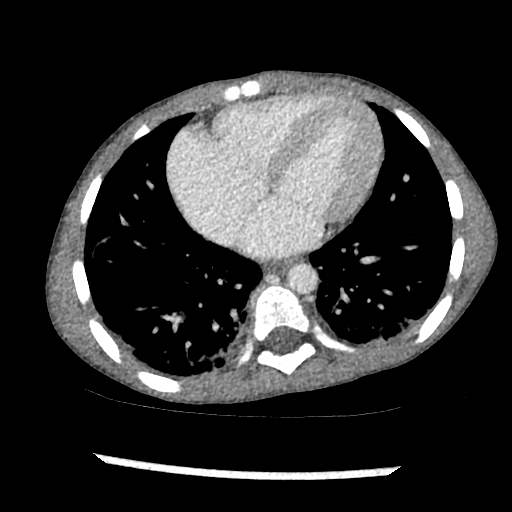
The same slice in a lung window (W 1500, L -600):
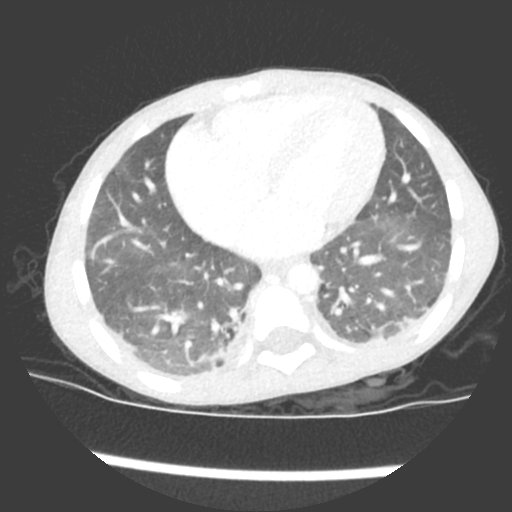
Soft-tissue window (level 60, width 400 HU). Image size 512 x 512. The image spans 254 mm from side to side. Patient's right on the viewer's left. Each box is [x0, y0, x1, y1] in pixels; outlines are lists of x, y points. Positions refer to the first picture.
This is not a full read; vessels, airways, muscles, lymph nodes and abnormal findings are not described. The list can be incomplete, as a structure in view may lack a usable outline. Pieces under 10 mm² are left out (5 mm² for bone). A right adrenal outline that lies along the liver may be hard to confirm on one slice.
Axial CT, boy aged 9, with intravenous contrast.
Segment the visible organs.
The spinal canal is at [268, 326, 297, 352]. Right lung: outline 183,114 190,114 191,118 173,136 165,156 165,181 173,203 193,231 204,240 254,262 261,269 261,278 245,302 242,310 244,319 241,320 235,307 229,310 237,332 225,348 220,347 208,358 211,368 200,373 176,375 155,369 139,359 133,353 135,348 104,322 92,300 84,266 84,246 92,207 110,169 129,146 163,122 with a hole 173,311 182,311 186,315 175,333 171,330 171,323 159,317; [214, 358, 222, 366]. Left lung: outline 371,104 388,110 431,157 445,187 451,217 451,254 443,288 437,300 420,317 405,317 404,322 398,323 400,329 387,338 380,334 363,343 355,343 339,337 318,310 316,293 321,282 318,271 322,267 310,262 310,254 350,224 372,194 386,150 382,128 with a hole 365,255 378,255 380,258 371,264 361,264 359,259 with a hole 341,287 350,298 347,304 337,300. Heart: outline 305,90 327,90 355,96 364,101 377,118 383,159 361,207 341,230 319,247 266,260 250,258 199,234 180,212 166,176 166,158 175,135 186,123 208,110 259,96. The esophagus is at [264, 255, 305, 275]. The skeleton is at [72, 261, 89, 303]; outline 98,175 101,181 89,214 83,223 80,219 81,204 90,184; outline 90,320 97,322 114,341 119,353 119,362 111,358 98,343 91,332 89,326; [134, 125, 148, 138]; [138, 372, 179, 392]; [225, 81, 259, 99]; [240, 344, 251, 362]; [254, 286, 308, 339]; outline 305,343 311,345 315,351 304,359 289,374 270,365 260,363 258,361 258,357 264,351 268,351 273,355 282,356 293,353; outline 316,326 323,334 331,340 342,344 351,349 352,351 329,347 325,345 317,337 318,333 314,329; outline 396,110 401,110 411,116 421,126 428,137 428,146 422,143 402,122 397,115; outline 448,295 451,297 451,301 443,319 424,340 417,341 419,337 419,330 427,317 433,311 434,308; [446, 180, 463, 218]; [450, 238, 464, 278]. The outer skin contour is at outline 269,70 328,72 361,78 387,90 422,114 458,154 487,201 496,230 493,262 477,293 449,330 422,353 396,367 330,387 238,404 186,405 144,395 81,359 63,341 50,319 46,303 46,269 60,216 92,156 131,117 193,86.